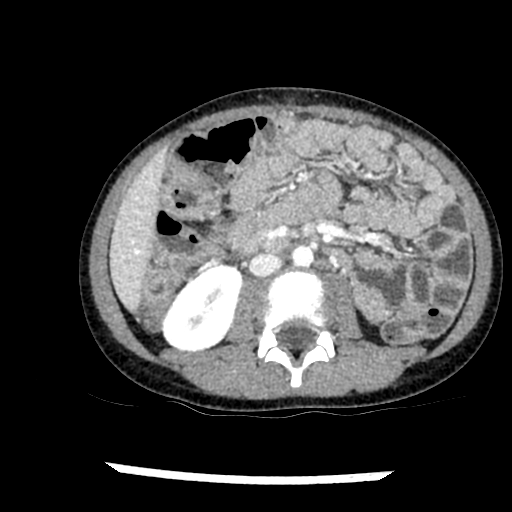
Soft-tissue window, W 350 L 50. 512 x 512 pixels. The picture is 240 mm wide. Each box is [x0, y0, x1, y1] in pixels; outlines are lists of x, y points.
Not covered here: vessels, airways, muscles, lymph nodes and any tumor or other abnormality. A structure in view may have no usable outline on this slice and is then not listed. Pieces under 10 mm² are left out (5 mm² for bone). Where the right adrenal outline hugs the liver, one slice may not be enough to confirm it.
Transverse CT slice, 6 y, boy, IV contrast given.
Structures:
- Liver: outline 162,147 167,149 153,217 151,252 144,268 139,304 136,309 130,310 120,299 112,279 112,231 132,182
- Large intestine: outline 271,111 293,115 299,121 287,141 266,150 228,188 225,195 229,223 228,254 213,257 195,268 171,302 159,330 145,329 137,311 152,252 169,145 188,132 225,120; [380, 305, 454, 345]
- Right kidney: outline 217,265 233,267 241,274 229,328 222,339 205,349 178,349 164,336 164,317 177,295 190,281
- Small intestine: outline 307,118 345,125 365,123 379,126 412,145 427,162 441,171 467,214 472,234 471,280 456,312 438,305 406,303 379,320 357,307 346,268 336,256 324,253 321,246 334,240 344,240 396,256 401,250 399,244 381,230 358,233 331,222 319,221 315,224 319,239 292,243 282,253 261,250 238,261 230,257 231,212 227,205 230,189 261,156 287,143
- Bones: outline 290,272 311,274 320,282 320,303 315,311 320,316 321,323 316,324 304,316 294,316 282,321 273,329 277,346 287,356 293,367 300,368 306,355 316,346 322,332 329,334 333,345 333,354 328,359 314,361 302,369 301,381 297,386 292,385 291,372 287,367 278,362 268,361 258,353 260,339 266,325 265,317 271,306 268,296 270,289 282,276
- Skin surface: outline 276,86 342,92 401,114 442,141 462,161 483,191 495,218 501,243 502,282 497,311 487,335 472,357 434,387 406,399 367,407 319,411 221,411 179,403 138,385 112,364 92,335 80,296 80,245 92,208 111,172 138,143 185,112 233,92